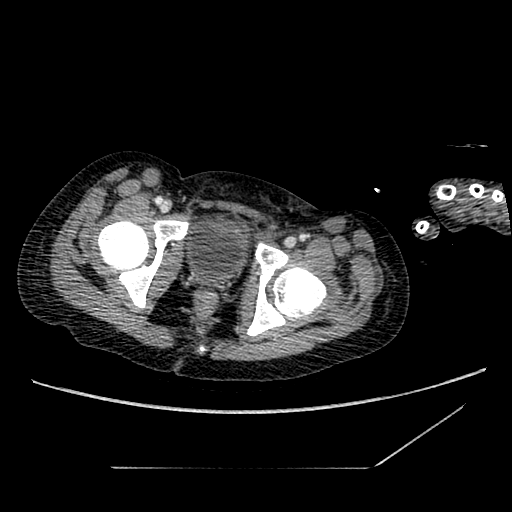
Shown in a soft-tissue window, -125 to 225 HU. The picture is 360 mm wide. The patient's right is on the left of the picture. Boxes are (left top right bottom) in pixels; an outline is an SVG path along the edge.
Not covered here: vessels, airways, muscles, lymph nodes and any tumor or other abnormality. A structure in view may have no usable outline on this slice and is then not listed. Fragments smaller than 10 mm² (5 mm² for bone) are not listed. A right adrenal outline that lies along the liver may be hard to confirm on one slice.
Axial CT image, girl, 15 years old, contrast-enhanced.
Anatomy:
Urinary bladder: outline M209 219H224L236 224L243 231L247 242L245 259L240 269L233 275L220 280H208L198 276L188 262L187 244L190 234L198 224Z; 15.2 cm². Rectum at (194 288 218 321); 3.4 cm². Right femoral head: (98 221 147 269); 9.4 cm². Left femoral head at (273 268 326 317); 10.0 cm². The other bones are at outline M159 220L184 221L187 222L188 225L186 233L181 239H170L165 244L160 264L151 279L146 292L145 306L141 308L134 304L125 286L120 281L119 276L125 270L136 267L140 268L143 265L148 266L152 263L157 249L155 245L156 235L153 226Z; outline M260 243L280 250L288 257L287 261L281 267L274 270L264 288L267 302L281 313L285 323L251 336L247 331L254 318L262 271L255 256L257 247Z; (417 221 428 233); (437 185 455 199); (469 184 484 197); (491 190 502 202). The skin surface is at outline M125 151L150 154L185 174L209 171L245 174L275 184L324 210L345 208L372 216L390 233L407 266L409 297L398 332L388 343L364 357L305 377L267 382L202 381L152 371L112 353L87 347L62 327L38 319L22 302L17 281L18 260L30 229L47 204L78 172L104 156Z; outline M447 178H477L497 184L510 215L508 218L510 228L497 231L474 225L458 231H443L431 241L416 238L410 229L412 220L427 212L432 187Z.